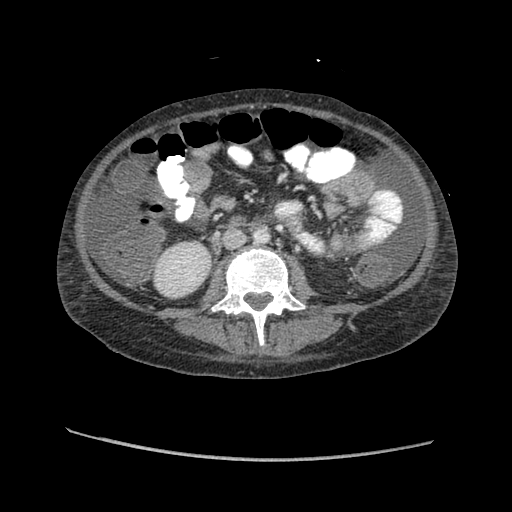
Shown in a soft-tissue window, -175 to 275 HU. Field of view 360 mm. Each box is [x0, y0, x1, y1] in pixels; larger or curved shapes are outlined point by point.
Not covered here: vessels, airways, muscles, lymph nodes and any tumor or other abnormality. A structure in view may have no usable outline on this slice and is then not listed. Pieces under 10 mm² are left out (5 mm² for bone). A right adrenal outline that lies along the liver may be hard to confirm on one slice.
Pediatric CT, axial slice, 12 y, boy.
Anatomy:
Duodenum at [227, 215, 251, 227]. Small intestine at outline 197,118 210,120 214,124 220,143 209,160 211,182 201,195 208,204 215,194 232,196 235,205 230,212 218,208 208,218 178,224 171,219 170,203 156,178 155,168 160,157 157,139 168,127; [226, 145, 253, 168]; [259, 149, 275, 161]; outline 306,142 321,150 341,147 352,151 379,190 393,190 400,195 403,204 401,221 386,240 351,257 315,257 271,216 273,203 294,198 303,204 304,229 310,234 327,240 334,230 354,232 362,226 363,215 356,209 327,220 318,186 295,177 282,154. Large intestine at outline 145,135 156,136 157,146 157,159 146,178 155,180 169,212 161,221 166,239 149,278 143,283 132,284 108,271 102,246 110,234 129,223 133,214 131,199 112,187 112,170 126,157 131,142; outline 269,106 330,120 343,129 344,137 332,147 320,147 305,140 283,151 273,149 264,134 248,145 225,145 221,142 217,133 217,122 222,115 245,110 260,110; [353, 251, 392, 287]. Right kidney: outline 187,240 198,241 207,248 211,256 210,271 201,285 192,293 178,298 166,297 154,286 154,268 160,255 167,248. Skeleton at outline 251,249 269,250 282,260 287,271 289,293 304,306 302,309 284,307 279,315 273,312 268,313 263,323 264,342 262,345 259,342 251,313 241,311 235,314 226,313 223,309 212,310 212,307 228,292 226,272 232,260 with a hole 249,291 258,293 268,291 274,297 261,311 256,311 243,300 243,296. Outer skin contour: outline 248,88 275,88 339,100 388,124 427,165 449,213 457,250 457,271 446,308 424,335 391,353 336,369 273,379 236,379 179,373 135,361 111,350 69,316 58,291 56,260 68,202 88,164 114,137 158,108 181,100.